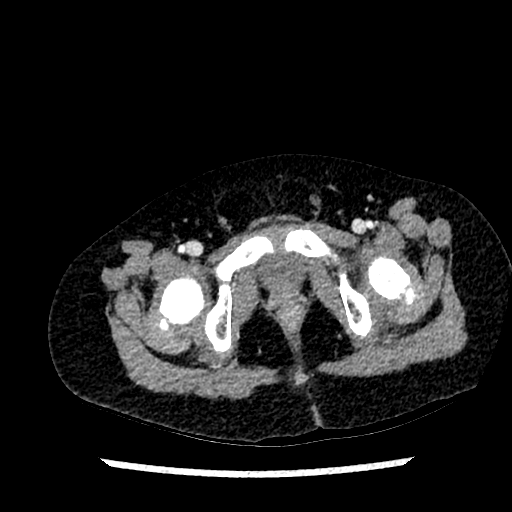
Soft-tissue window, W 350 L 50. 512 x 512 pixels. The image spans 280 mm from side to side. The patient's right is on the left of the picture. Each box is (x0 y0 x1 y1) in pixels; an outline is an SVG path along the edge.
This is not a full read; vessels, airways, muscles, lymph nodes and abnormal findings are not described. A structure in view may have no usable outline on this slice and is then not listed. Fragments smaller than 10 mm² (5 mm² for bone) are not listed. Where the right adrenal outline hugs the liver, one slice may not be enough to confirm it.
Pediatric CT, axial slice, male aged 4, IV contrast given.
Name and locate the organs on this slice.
[{"structure": "urinary bladder", "location": ["outline M267 254H288L300 259L305 266V278L303 282L295 289L285 292L272 291L265 288L258 277V269L261 260Z"]},
{"structure": "rectum", "location": ["outline M292 299L299 301L305 307L303 317L299 326L295 331L292 332L284 326L277 315L278 309L284 303Z"]},
{"structure": "right proximal femur", "location": ["outline M179 277H191L199 283L203 293V305L200 311L192 318L180 323H173L169 321L167 329L163 330L160 327V321L163 316L160 311L162 296L168 284L173 279Z"]},
{"structure": "left proximal femur", "location": ["outline M378 258H387L392 260L408 275L414 293V300L411 304L406 305L400 297H385L372 286L368 277V270L372 263Z"]},
{"structure": "other bones", "location": ["outline M223 284L229 286L231 294V342L230 346L226 350L219 351L214 348L213 344L209 340L205 332V322L207 315L218 301L219 289L220 286Z", "outline M256 236H262L267 238L272 245L273 251H266L254 262L234 270L229 280L225 281L221 279L216 272V269L220 263L243 242Z", "outline M299 229L309 230L313 232L325 244L329 250V253L313 257L306 256L295 250H287L284 245L287 235L291 231Z", "outline M342 274L345 275V279L349 286L353 290L361 294L368 304L371 325L368 332L364 336L356 334L349 326L344 303L342 301V297L339 291L341 279L340 276Z"]},
{"structure": "skin surface", "location": ["outline M277 154L344 158L435 182L460 193L481 212L510 254L511 272L510 298L493 349L477 381L458 395L387 421L354 429L323 430L259 442L179 433L96 407L72 393L56 371L48 342L50 308L70 263L103 234L169 190L222 166Z"]}]